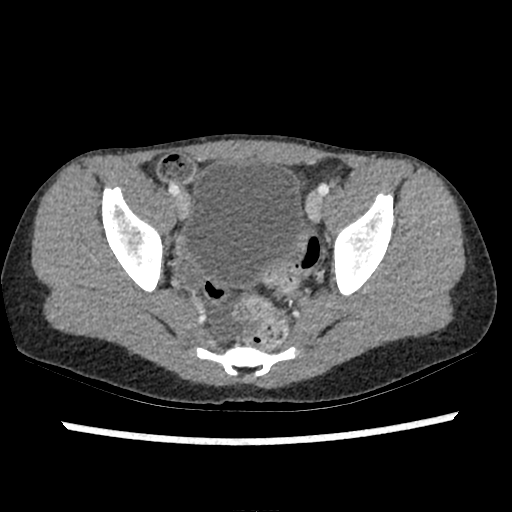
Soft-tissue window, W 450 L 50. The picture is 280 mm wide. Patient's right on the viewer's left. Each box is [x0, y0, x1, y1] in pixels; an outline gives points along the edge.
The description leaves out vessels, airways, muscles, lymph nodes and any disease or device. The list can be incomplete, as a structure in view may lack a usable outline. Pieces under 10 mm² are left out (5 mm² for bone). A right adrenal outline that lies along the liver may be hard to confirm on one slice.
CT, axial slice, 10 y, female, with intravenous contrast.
Outlined structures:
| Structure | Location |
|---|---|
| Large intestine | [155, 152, 197, 183]; [202, 277, 227, 301]; [231, 293, 275, 324]; outline 308,223 318,231 321,239 322,252 319,262 315,269 302,279 299,288 281,299 276,299 266,289 263,280 268,272 284,262 294,251 |
| Gonad (ovary) | [175, 257, 205, 289] |
| Urinary bladder | outline 222,160 277,164 291,170 300,183 304,227 297,243 257,284 238,290 227,288 201,270 182,252 179,244 180,232 192,208 192,187 196,176 207,165 |
| Rectum | [243, 311, 289, 351] |
| Skeleton | outline 115,187 121,190 122,197 132,213 159,235 162,245 160,275 156,286 151,291 140,287 128,275 107,241 102,219 103,192 106,188; outline 237,346 251,347 270,355 279,354 293,347 295,349 295,356 289,359 277,361 266,373 262,375 255,374 263,367 261,364 255,366 232,365 231,367 236,373 235,375 231,375 226,372 224,367 219,362 206,358 200,358 198,357 196,351 197,348 203,348 213,354 223,355 227,351; outline 380,193 389,194 392,197 393,223 387,248 371,275 355,291 345,295 339,290 335,279 335,240 344,228 360,218 371,207 |
| Outer skin contour | outline 218,134 282,135 358,150 397,152 417,158 439,172 468,206 492,265 496,302 491,322 482,338 466,352 380,389 345,399 308,404 199,405 162,401 77,375 26,355 16,342 1,298 1,261 26,206 38,189 60,167 87,152 166,144 |